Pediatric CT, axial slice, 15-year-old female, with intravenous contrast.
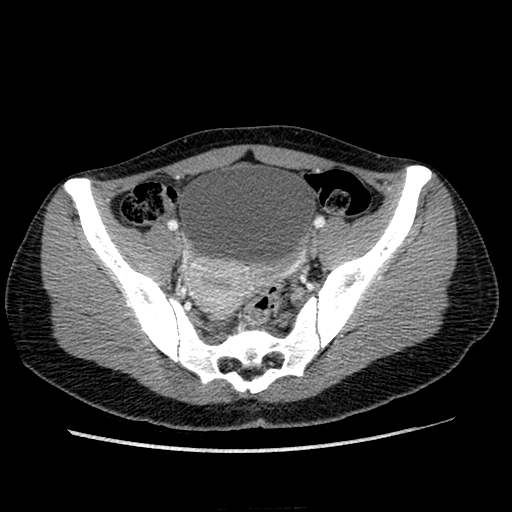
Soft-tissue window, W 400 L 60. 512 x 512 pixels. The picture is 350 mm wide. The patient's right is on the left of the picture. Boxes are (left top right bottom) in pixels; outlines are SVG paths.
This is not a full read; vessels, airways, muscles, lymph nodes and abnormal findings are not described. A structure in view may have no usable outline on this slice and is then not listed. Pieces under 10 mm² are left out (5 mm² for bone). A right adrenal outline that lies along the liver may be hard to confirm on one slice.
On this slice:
Large bowel: (119 181 179 224); (256 276 283 289); (302 167 372 216)
Bladder: outline M244 165L268 166L290 172L306 184L313 197V212L301 243L288 258L274 266L195 257L189 250L180 216V203L187 186L210 172Z
Uterus with cervix: outline M192 260L230 262L245 266L249 270V287L233 313L222 319H214L204 313L194 302L187 284V268Z
Rectum: (245 285 279 324)
Bone: outline M410 166L427 168L431 175L421 187L411 227L402 242L378 269L342 328L323 347H319L304 366L303 373L300 376L287 374L277 377L255 393L248 388L239 391L222 377L203 383L196 372L179 360L174 361L153 343L127 304L115 274L89 244L75 202L64 186L75 178L89 180L102 223L124 261L134 271L150 277L168 301L170 298L177 301L198 338L213 346L222 344L241 330L264 331L280 339L289 335L301 309L311 297H319L318 293L333 269L367 253L382 236L394 215Z with a hole M274 350L283 354L282 367L279 370L271 368L250 382L235 372L224 375L217 369L218 361L226 355L247 365H259L262 356Z
Body surface (skin): outline M271 125L306 128L372 152L423 162L443 175L455 189L481 234L499 294L497 314L491 327L456 366L440 381L418 393L332 425L292 431L246 429L211 433H179L147 423L117 419L77 402L36 375L24 362L16 344L4 303V290L18 247L48 193L72 174L117 164L188 134L216 128Z